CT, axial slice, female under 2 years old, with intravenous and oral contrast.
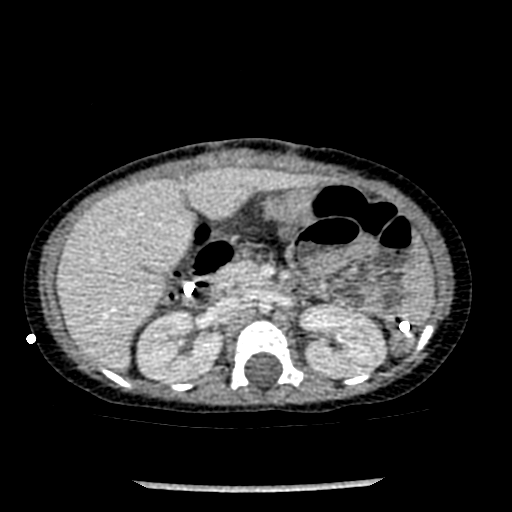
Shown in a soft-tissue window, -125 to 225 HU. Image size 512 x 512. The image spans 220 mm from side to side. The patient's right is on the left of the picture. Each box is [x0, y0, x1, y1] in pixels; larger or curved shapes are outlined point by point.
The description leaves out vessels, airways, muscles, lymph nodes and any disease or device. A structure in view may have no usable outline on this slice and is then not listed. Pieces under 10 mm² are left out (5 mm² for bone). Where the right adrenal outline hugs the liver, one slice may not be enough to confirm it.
Anatomy:
- Liver: outline 235,166 335,177 311,187 256,191 236,212 222,220 199,214 187,249 163,274 165,288 153,314 132,337 129,368 126,371 109,369 88,357 72,340 56,290 64,243 76,223 96,202 131,184 153,178 177,179 205,169
- Right kidney: outline 179,310 189,312 194,322 182,348 184,353 188,352 197,335 203,331 218,330 223,334 223,343 214,364 202,376 180,383 161,382 144,377 135,360 140,334 160,315
- Large bowel: outline 201,217 206,217 213,221 216,226 216,232 194,250 179,275 176,283 176,296 178,303 172,307 161,307 159,303 167,287 167,282 164,276 187,253 190,246 194,227 196,222; [262, 188, 316, 225]; [389, 333, 414, 357]
- Duodenum: outline 217,237 228,238 233,242 240,251 241,257 218,268 210,275 212,283 223,294 217,301 205,309 187,308 180,302 178,296 179,280 194,253 203,244; [264, 282, 308, 301]
- Pancreas: [212, 258, 269, 293]
- Vertebral canal: [243, 351, 282, 388]
- Small bowel: outline 332,180 352,183 374,197 387,198 406,214 419,232 429,253 435,281 433,306 419,333 390,332 378,318 314,297 294,281 278,230 306,223 312,216 311,201 319,186
- Left kidney: outline 317,303 329,303 361,314 379,328 387,345 387,355 373,372 336,378 314,369 306,361 304,350 309,342 318,337 302,328 299,317 306,307
- Bone: [103, 370, 129, 386]; [172, 384, 191, 390]; outline 260,321 268,322 276,327 285,338 291,364 303,374 297,385 291,382 279,383 278,380 284,369 281,361 273,353 262,350 253,353 243,365 243,374 247,383 245,385 239,385 234,389 231,386 233,370 236,363 235,356 237,353 238,338 245,328 254,322; [345, 376, 367, 384]; [418, 326, 432, 349]
- Body surface (skin): outline 246,137 333,148 382,164 419,186 451,220 462,239 471,271 469,314 452,351 417,387 382,403 318,414 175,413 121,406 95,397 59,374 38,350 26,320 23,273 29,248 45,220 81,188 126,163 179,146